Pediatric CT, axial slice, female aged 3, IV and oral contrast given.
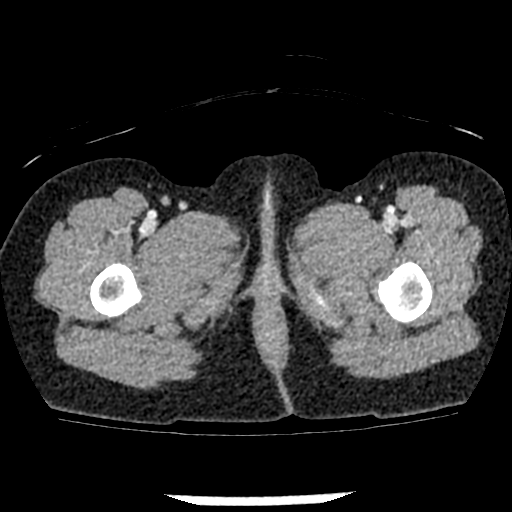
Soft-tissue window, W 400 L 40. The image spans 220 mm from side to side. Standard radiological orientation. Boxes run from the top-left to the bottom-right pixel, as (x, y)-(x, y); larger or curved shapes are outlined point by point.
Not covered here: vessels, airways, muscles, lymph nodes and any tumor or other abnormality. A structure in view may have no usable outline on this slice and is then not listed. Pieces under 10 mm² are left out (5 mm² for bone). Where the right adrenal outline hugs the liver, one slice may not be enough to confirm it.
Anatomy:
[{"structure": "upper right femur", "location": ["(90, 263)-(140, 315)"]},
{"structure": "upper left femur", "location": ["(378, 262)-(431, 321)"]},
{"structure": "body surface (skin)", "location": ["outline (411, 151) (450, 154) (475, 164) (497, 183) (510, 208) (507, 212) (511, 239) (507, 298) (510, 303) (483, 371) (468, 395) (457, 404) (398, 418) (293, 418) (259, 424) (148, 425) (67, 413) (53, 406) (37, 387) (1, 303) (4, 298) (0, 247) (1, 237) (23, 206) (54, 175) (91, 160) (120, 157) (146, 162) (176, 181) (195, 184) (210, 180) (242, 158) (290, 154) (304, 159) (330, 184) (343, 185) (357, 179) (380, 161)"]}]